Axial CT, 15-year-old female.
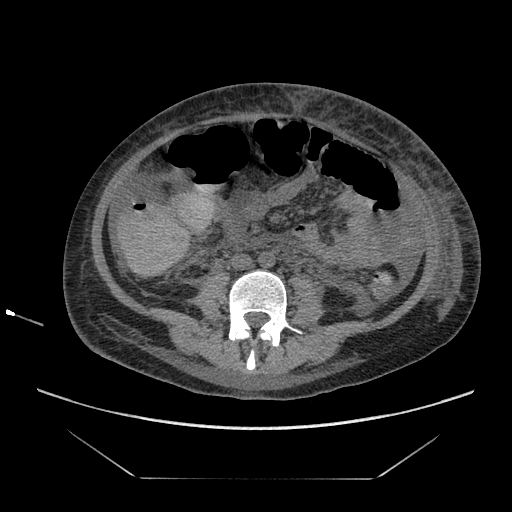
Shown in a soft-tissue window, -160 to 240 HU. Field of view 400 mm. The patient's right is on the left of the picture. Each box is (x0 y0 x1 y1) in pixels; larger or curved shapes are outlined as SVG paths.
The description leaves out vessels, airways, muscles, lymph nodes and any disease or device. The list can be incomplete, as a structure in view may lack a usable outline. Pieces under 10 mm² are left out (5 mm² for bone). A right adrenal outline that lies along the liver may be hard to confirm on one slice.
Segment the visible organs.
Large intestine: outline M213 123H237L245 130L251 142L247 167L221 188L208 227L204 232L190 236L185 255L163 273L141 279L130 270L118 245L115 231L118 209L126 198L134 194L148 195L161 201L170 194L185 191L189 180L182 171L166 163L164 147L177 134Z; (369 270 391 298)
Small intestine: outline M270 118L312 124L386 163L415 203L423 230V252L368 269L328 265L309 255L295 242L291 226L314 220L321 239L333 244L331 227L343 231L350 216L333 202L344 191V186L320 176L287 204L270 209L256 222L247 221L242 212L248 201L258 192L283 180L261 164L251 136L253 121Z
Bones: outline M253 272H268L276 276L281 281L285 291V320L287 324L281 329L276 345L270 339L261 337L262 327L270 320V316L265 311L246 312L243 317L248 326V335L236 339L230 338V293L240 278Z; (247 353 254 369)
Skin surface: outline M255 82L325 88L375 106L412 130L457 184L469 207L479 239V284L473 306L460 329L422 359L371 381L312 397L247 400L193 393L148 377L99 355L77 334L64 298V251L76 205L95 171L125 138L165 109L209 90Z